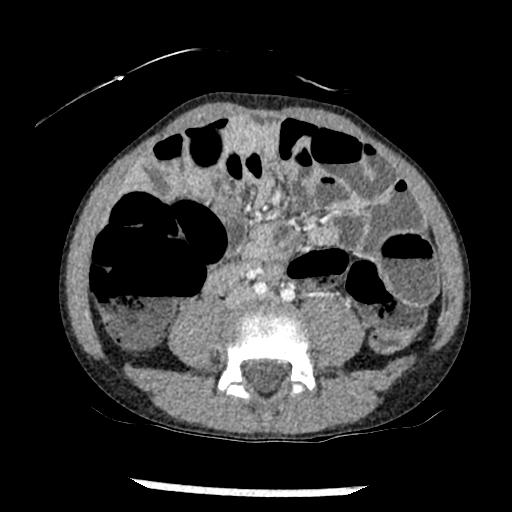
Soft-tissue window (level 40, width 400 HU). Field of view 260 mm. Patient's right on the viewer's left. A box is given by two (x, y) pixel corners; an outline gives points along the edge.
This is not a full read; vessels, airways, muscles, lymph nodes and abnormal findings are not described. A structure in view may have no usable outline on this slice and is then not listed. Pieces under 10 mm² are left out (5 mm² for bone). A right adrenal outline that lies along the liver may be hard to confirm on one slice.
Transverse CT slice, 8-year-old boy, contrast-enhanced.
Anatomy:
Large bowel: outline (131, 189) (149, 190) (165, 201) (181, 197) (203, 201) (219, 214) (229, 235) (228, 248) (209, 271) (200, 293) (178, 307) (163, 339) (143, 350) (126, 349) (113, 341) (89, 290) (94, 236) (106, 221) (115, 201); (189, 127)-(223, 168); outline (321, 247) (340, 247) (353, 259) (374, 262) (395, 296) (407, 304) (426, 308) (427, 319) (408, 345) (391, 355) (377, 352) (370, 344) (369, 329) (343, 288) (301, 290) (286, 278) (284, 269) (292, 258)
Small bowel: outline (248, 111) (302, 118) (358, 136) (379, 150) (407, 181) (423, 207) (427, 234) (438, 258) (437, 296) (425, 304) (406, 301) (390, 288) (374, 259) (340, 244) (305, 243) (294, 247) (278, 278) (261, 279) (259, 277) (265, 269) (255, 265) (224, 289) (205, 294) (204, 289) (213, 272) (238, 257) (237, 254) (228, 254) (230, 232) (222, 214) (209, 201) (194, 195) (165, 199) (141, 186) (121, 193) (119, 189) (137, 159) (165, 136) (195, 124) with a hole (202, 125) (218, 128) (226, 141) (221, 161) (208, 170) (193, 167) (188, 159) (189, 137)
Bone: outline (249, 320) (286, 330) (295, 327) (296, 333) (306, 344) (306, 354) (313, 377) (312, 387) (291, 378) (292, 366) (288, 361) (268, 357) (245, 359) (241, 362) (239, 384) (246, 393) (244, 397) (233, 395) (219, 387) (220, 379) (228, 365) (228, 350) (242, 342) (246, 335) (245, 323)
Body surface (skin): outline (215, 92) (292, 95) (341, 106) (414, 160) (445, 200) (467, 256) (469, 315) (463, 341) (448, 372) (436, 388) (407, 413) (351, 435) (308, 441) (253, 442) (192, 435) (161, 427) (132, 413) (106, 394) (77, 359) (62, 322) (59, 274) (66, 236) (82, 198) (104, 167) (126, 146) (176, 107)